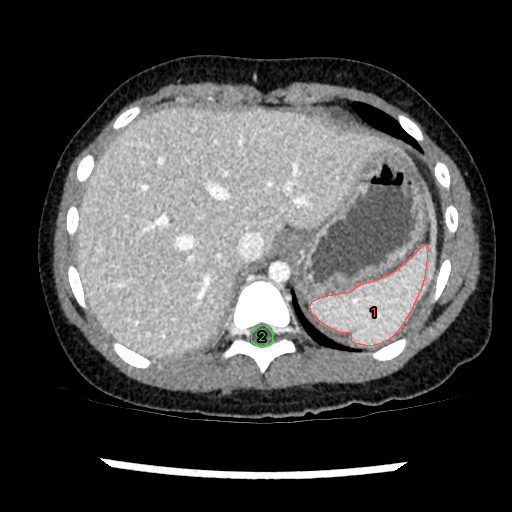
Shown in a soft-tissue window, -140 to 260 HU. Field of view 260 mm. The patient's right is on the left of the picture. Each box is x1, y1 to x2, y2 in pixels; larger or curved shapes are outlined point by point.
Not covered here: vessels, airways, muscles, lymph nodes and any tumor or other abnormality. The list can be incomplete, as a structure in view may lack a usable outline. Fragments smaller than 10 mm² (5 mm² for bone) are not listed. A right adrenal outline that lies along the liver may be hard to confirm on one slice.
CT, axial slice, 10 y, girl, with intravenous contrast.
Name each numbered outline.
1: spleen
2: spinal canal
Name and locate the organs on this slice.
Spinal canal: x1=251 y1=325 x2=272 y2=347
Left lung: outline [298, 311, 320, 334, 328, 340, 330, 340, 335, 345, 324, 345, 317, 341, 306, 330]; outline [357, 103, 366, 104, 392, 118, 412, 138, 414, 142, 412, 144, 369, 123, 355, 109, 355, 104]; 3.0 cm²
Liver: outline [168, 108, 292, 112, 338, 128, 383, 138, 391, 145, 380, 149, 371, 158, 353, 183, 346, 200, 315, 229, 286, 222, 279, 228, 271, 249, 265, 253, 265, 238, 260, 230, 243, 233, 236, 243, 242, 262, 223, 322, 213, 340, 191, 351, 150, 356, 120, 342, 94, 314, 80, 278, 77, 241, 84, 194, 106, 150, 128, 127]; outline [426, 188, 429, 192, 435, 213, 436, 249, 433, 273, 424, 293, 421, 296, 426, 281, 428, 258, 431, 245, 431, 223, 426, 196]; 123.0 cm²
Spleen: outline [425, 244, 428, 251, 423, 284, 405, 321, 389, 339, 374, 345, 354, 343, 350, 333, 328, 327, 311, 313, 311, 301, 348, 292, 360, 284, 381, 278, 398, 268]; 15.0 cm²
Stomach: outline [395, 145, 408, 156, 421, 181, 426, 206, 426, 230, 422, 240, 402, 262, 386, 273, 359, 281, 344, 290, 307, 299, 302, 290, 302, 269, 312, 236, 348, 201, 356, 182, 373, 158]; 29.4 cm²
Bones: x1=66 y1=207 x2=78 y2=234; outline [71, 266, 76, 269, 79, 275, 84, 293, 85, 306, 82, 306, 78, 302, 70, 286, 68, 279, 68, 270]; x1=77 y1=155 x2=94 y2=181; x1=114 y1=107 x2=139 y2=128; outline [116, 343, 119, 343, 143, 356, 149, 361, 149, 364, 144, 368, 138, 368, 130, 365, 124, 361, 114, 349, 114, 344]; outline [236, 340, 248, 342, 260, 348, 270, 346, 273, 343, 277, 343, 282, 340, 287, 340, 293, 344, 294, 350, 292, 352, 287, 352, 276, 356, 262, 372, 255, 360, 249, 355, 244, 353, 236, 353, 231, 356, 225, 356, 225, 353]; x1=233 y1=282 x2=289 y2=328; outline [401, 339, 405, 340, 404, 348, 399, 354, 390, 360, 379, 360, 373, 355, 383, 347]; x1=399 y1=116 x2=422 y2=140; x1=434 y1=162 x2=450 y2=187; x1=434 y1=260 x2=450 y2=299; x1=445 y1=206 x2=458 y2=232
Skin surface: outline [195, 55, 357, 60, 395, 74, 433, 106, 458, 135, 475, 162, 493, 217, 495, 278, 491, 330, 486, 344, 475, 357, 433, 390, 411, 399, 279, 419, 230, 419, 143, 409, 104, 394, 77, 371, 52, 325, 39, 273, 40, 219, 52, 175, 74, 134, 118, 86, 152, 66]